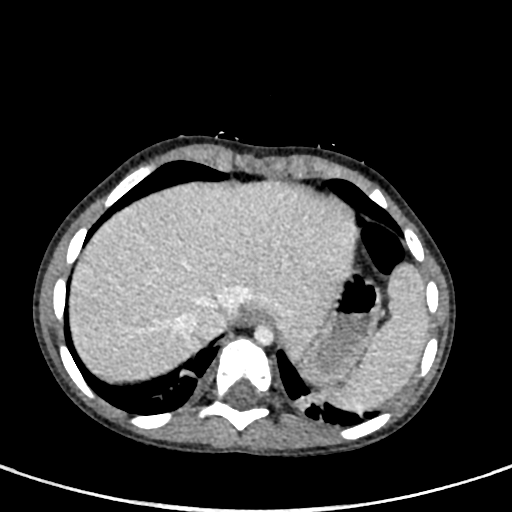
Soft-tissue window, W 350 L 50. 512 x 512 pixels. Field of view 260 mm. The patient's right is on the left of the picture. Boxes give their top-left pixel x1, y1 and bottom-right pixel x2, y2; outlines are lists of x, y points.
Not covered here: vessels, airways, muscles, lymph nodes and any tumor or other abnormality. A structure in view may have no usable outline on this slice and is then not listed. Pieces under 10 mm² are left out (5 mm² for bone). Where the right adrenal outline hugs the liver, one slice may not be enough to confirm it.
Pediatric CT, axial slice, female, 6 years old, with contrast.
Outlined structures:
Liver: outline [256, 182, 277, 182, 326, 194, 345, 204, 353, 214, 356, 230, 353, 259, 339, 277, 327, 315, 301, 356, 295, 361, 290, 359, 280, 331, 267, 311, 244, 307, 228, 327, 156, 377, 136, 383, 114, 384, 96, 376, 76, 350, 69, 311, 76, 267, 95, 234, 128, 206, 175, 186]. The right lung is at outline [70, 347, 74, 350, 74, 354, 82, 366, 94, 378, 108, 386, 133, 388, 156, 382, 171, 374, 175, 375, 175, 380, 172, 384, 158, 393, 153, 393, 147, 398, 148, 400, 156, 398, 162, 402, 166, 391, 172, 392, 181, 386, 187, 378, 192, 379, 195, 384, 186, 399, 173, 409, 160, 413, 127, 411, 111, 403, 94, 390, 85, 379]; outline [171, 162, 192, 162, 200, 164, 220, 172, 224, 175, 224, 177, 221, 179, 190, 179, 187, 181, 180, 181, 160, 187, 140, 197, 132, 199, 118, 209, 112, 209, 125, 194, 127, 194, 145, 178, 160, 167]; x1=188 y1=350 x2=215 y2=375. The spinal canal is at x1=228 y1=380 x2=255 y2=410. Esophagus at x1=238 y1=310 x2=268 y2=326. Left lung: outline [280, 353, 283, 354, 292, 366, 306, 388, 305, 392, 300, 393, 295, 397, 290, 396, 288, 394, 284, 382, 282, 380, 282, 376, 280, 374, 280, 366, 278, 364, 278, 355]; outline [332, 180, 344, 180, 358, 188, 372, 202, 388, 214, 395, 224, 395, 226, 392, 227, 387, 223, 370, 216, 347, 201, 329, 185, 329, 182]. The stomach is at outline [350, 270, 367, 274, 379, 288, 381, 301, 375, 330, 362, 355, 341, 379, 330, 385, 310, 384, 299, 371, 300, 361, 323, 329, 340, 280]. The spleen is at outline [402, 263, 410, 264, 418, 272, 427, 307, 427, 336, 419, 361, 402, 387, 385, 401, 365, 409, 334, 405, 318, 391, 342, 385, 378, 331, 391, 319, 388, 283, 392, 272]. Large intestine at outline [357, 213, 389, 228, 403, 242, 406, 252, 405, 258, 399, 262, 386, 277, 381, 276, 375, 271, 362, 247, 356, 224]. Skeleton: x1=54 y1=280 x2=65 y2=316; outline [63, 347, 68, 351, 71, 356, 73, 362, 89, 389, 90, 395, 86, 394, 80, 389, 64, 366, 60, 353]; x1=67 y1=230 x2=85 y2=262; outline [142, 168, 146, 168, 148, 172, 115, 201, 108, 204, 106, 201, 114, 189, 128, 176]; x1=134 y1=414 x2=169 y2=428; outline [216, 402, 219, 402, 241, 412, 256, 408, 263, 408, 266, 410, 267, 413, 264, 416, 253, 420, 243, 428, 239, 429, 227, 418, 221, 415, 213, 413, 202, 415, 201, 413, 204, 409]; x1=217 y1=340 x2=269 y2=393; outline [384, 414, 387, 415, 387, 420, 381, 426, 373, 431, 353, 439, 347, 438, 343, 435, 343, 432, 345, 430]; x1=371 y1=190 x2=385 y2=206; x1=405 y1=230 x2=423 y2=259; x1=422 y1=340 x2=436 y2=373; x1=426 y1=283 x2=437 y2=310. Outer skin contour: outline [179, 136, 216, 136, 266, 146, 312, 146, 332, 150, 376, 171, 409, 206, 431, 236, 449, 271, 455, 298, 455, 323, 451, 347, 439, 380, 422, 407, 403, 426, 371, 445, 325, 455, 256, 457, 185, 453, 123, 437, 85, 413, 65, 393, 44, 358, 33, 322, 34, 287, 44, 253, 71, 210, 115, 169, 145, 148].